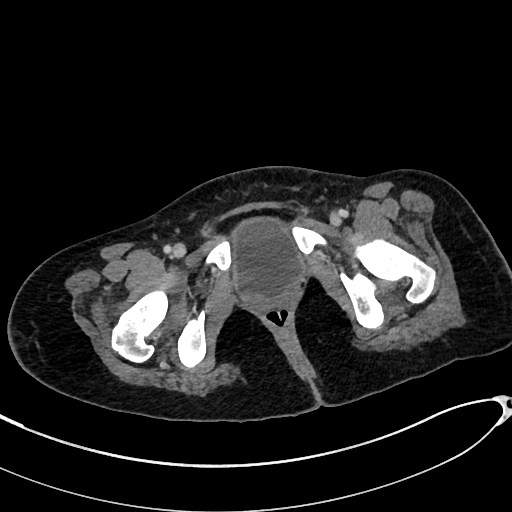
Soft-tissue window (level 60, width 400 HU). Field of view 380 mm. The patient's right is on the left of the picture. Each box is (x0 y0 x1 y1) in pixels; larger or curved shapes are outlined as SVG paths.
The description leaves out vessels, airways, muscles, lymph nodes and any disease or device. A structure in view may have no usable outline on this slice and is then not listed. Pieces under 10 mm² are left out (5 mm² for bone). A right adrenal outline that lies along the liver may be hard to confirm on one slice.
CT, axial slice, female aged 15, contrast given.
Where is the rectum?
Outline M278 305L287 306L292 313L295 332L293 337L282 340L275 339L272 332L262 320V314L266 309Z.
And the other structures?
- Right proximal femur: outline M156 290L165 291L168 301L167 311L163 319L143 339L146 344L153 346V353L146 360L135 362L122 356L112 347L111 333L124 312L146 294Z
- Urinary bladder: outline M254 216L277 219L289 233L304 261L303 276L291 293L279 300L258 305L242 301L231 278L232 230L240 221Z
- Left proximal femur: outline M375 238H380L401 248L435 271L432 289L425 299L419 303H413L406 298L405 295L413 283V279L410 276L404 275L396 280H387L377 277L364 267L354 253V248L358 244Z
- Other bones: outline M201 313H203L204 317L203 331L205 337V354L198 363L192 367H188L183 364L180 360L178 354V339L186 325L191 320L196 319Z; outline M222 242H227L229 245L230 263L226 269H221L214 262L207 261L209 253Z; outline M295 227H301L316 232L323 238L324 242L317 243L308 253L303 252L298 246L292 232V230Z; outline M341 274H344L350 279H352L357 274H361L373 284L374 297L381 306L383 313V320L379 325L376 327H365L358 321L352 301L340 277Z
- Skin surface: outline M266 166H292L351 176L421 170L447 181L471 205L510 263L511 346L488 355L454 361L352 403L322 407L292 417L243 423L168 421L104 409L54 391L20 365L8 339L10 309L24 281L45 260L69 246L146 218L208 180Z